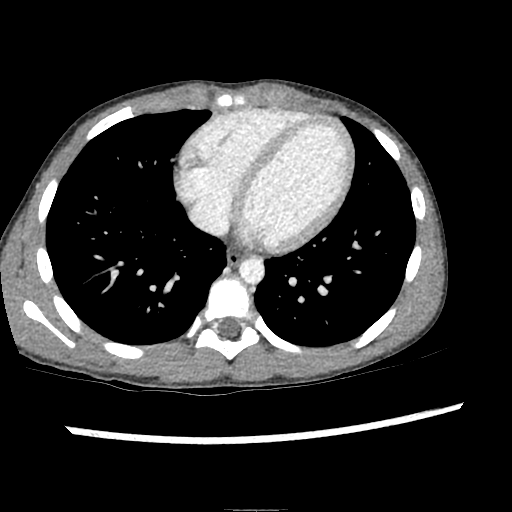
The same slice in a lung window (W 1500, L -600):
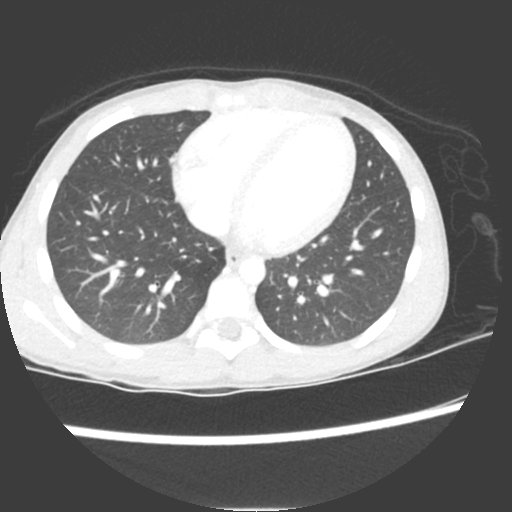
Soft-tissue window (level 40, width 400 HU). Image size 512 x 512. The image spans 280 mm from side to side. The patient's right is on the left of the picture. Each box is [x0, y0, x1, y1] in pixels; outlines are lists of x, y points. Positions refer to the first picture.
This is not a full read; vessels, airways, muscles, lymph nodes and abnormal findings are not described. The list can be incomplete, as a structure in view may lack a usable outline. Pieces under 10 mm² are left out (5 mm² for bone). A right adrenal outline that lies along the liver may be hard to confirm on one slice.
Pediatric CT, axial slice, boy, 10 years old, with intravenous contrast.
On this slice:
- Spinal canal: [219, 317, 240, 337]
- Right lung: outline 179,110 207,110 210,115 186,137 169,159 175,200 197,229 216,238 225,247 225,266 209,285 205,303 180,335 156,343 115,341 83,321 64,298 54,278 46,246 48,213 60,181 93,138 115,124 137,116 with a hole 119,259 126,264 119,268 120,274 114,284 100,295 109,283 109,273 93,278 91,275 with a hole 175,271 180,278 164,296 161,291
- Left lung: outline 343,118 368,130 397,165 409,191 415,240 399,292 382,315 363,332 346,341 330,345 300,345 283,339 266,324 256,307 254,294 266,275 266,260 281,258 307,244 330,224 342,207 350,191 356,165 356,148 with a hole 355,239 362,247 360,250 351,247 with a hole 329,273 332,282 325,285 329,292 321,296 315,289 323,282 321,278 with a hole 290,275 298,279 293,288 287,282
- Heart: outline 250,108 330,115 344,126 352,143 353,171 339,208 319,232 288,251 268,253 251,250 199,228 189,217 175,190 176,162 192,134 218,115
- Esophagus: [227, 249, 244, 268]
- Skeleton: outline 26,300 33,302 38,307 44,317 56,329 73,342 74,346 70,347 44,324 29,317 23,310 23,303; [36, 248, 52, 282]; outline 52,180 54,180 56,183 55,193 45,217 42,221 40,221 38,217 39,203 45,189; outline 55,296 60,297 75,314 79,321 79,331 73,330 61,318 54,304 53,300; outline 128,106 131,108 132,116 114,123 90,138 87,137 89,131 98,122 105,117; [104, 343, 142, 358]; [188, 317, 200, 336]; outline 247,327 250,327 255,330 258,336 258,340 254,344 242,349 230,359 228,359 216,349 208,346 196,347 198,338 205,329 212,330 222,341 229,340 231,342 236,342 241,339 242,333; [205, 279, 248, 321]; [218, 95, 232, 105]; outline 259,316 261,317 265,325 276,336 297,347 299,351 287,351 272,344 255,326 255,322; outline 391,309 394,309 395,312 390,322 384,329 366,344 360,347 356,347 355,345 363,334; [374, 130, 399, 159]; [406, 246, 421, 281]; [411, 187, 425, 219]
- Outer skin contour: outline 266,79 306,84 364,106 386,121 415,154 437,203 447,255 445,298 437,319 428,331 407,348 373,365 324,382 294,387 160,391 99,381 29,359 16,343 1,301 1,229 66,130 92,108 139,89 186,80 243,82